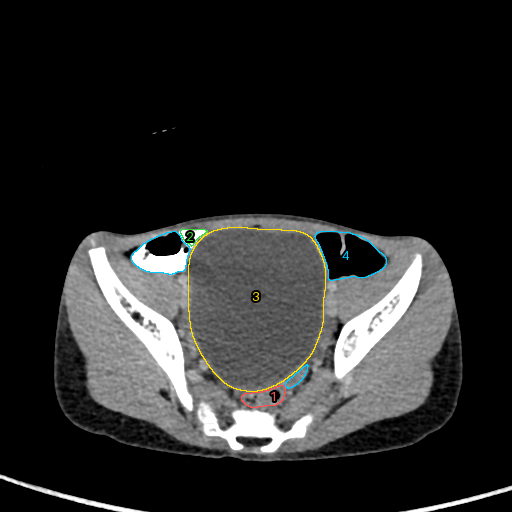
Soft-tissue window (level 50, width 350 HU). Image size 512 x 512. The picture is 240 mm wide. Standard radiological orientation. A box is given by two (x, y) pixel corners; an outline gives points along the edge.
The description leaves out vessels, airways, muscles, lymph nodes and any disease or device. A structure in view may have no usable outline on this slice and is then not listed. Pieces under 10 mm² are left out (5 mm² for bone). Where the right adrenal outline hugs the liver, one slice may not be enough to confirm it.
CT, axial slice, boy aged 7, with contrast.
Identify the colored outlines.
1: rectum
2: small intestine
3: urinary bladder
4: large intestine
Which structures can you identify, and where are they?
| Organ or tissue | Where |
|---|---|
| Small intestine | (180, 229)-(207, 246) |
| Large intestine | (131, 231)-(190, 274); (285, 364)-(308, 388); outline (319, 231) (350, 232) (365, 238) (385, 256) (385, 266) (366, 277) (351, 276) (329, 280) (324, 257) (314, 236) |
| Urinary bladder | outline (227, 227) (303, 232) (317, 245) (325, 267) (323, 322) (312, 353) (283, 381) (257, 391) (240, 390) (224, 383) (201, 355) (190, 328) (190, 254) (204, 235) |
| Rectum | (241, 385)-(285, 407) |
| Bones | outline (100, 247) (104, 249) (110, 267) (124, 287) (138, 301) (172, 324) (182, 349) (185, 385) (191, 397) (191, 409) (182, 403) (168, 375) (144, 343) (108, 303) (96, 278) (89, 254) (91, 249); outline (202, 404) (207, 406) (214, 415) (217, 426) (222, 431) (228, 430) (236, 423) (233, 414) (236, 411) (242, 410) (268, 414) (273, 419) (273, 425) (283, 433) (288, 432) (297, 421) (305, 416) (310, 416) (311, 420) (306, 425) (305, 433) (302, 437) (289, 437) (283, 440) (273, 451) (262, 451) (261, 449) (272, 441) (271, 437) (256, 435) (237, 435) (235, 440) (242, 447) (240, 449) (233, 449) (225, 438) (205, 433) (204, 423) (198, 414); outline (417, 255) (421, 259) (421, 272) (416, 291) (409, 305) (366, 354) (343, 376) (338, 377) (335, 373) (334, 353) (343, 327) (384, 298) (401, 279) |
| Skin surface | outline (234, 213) (300, 215) (371, 235) (417, 237) (436, 250) (451, 279) (462, 346) (461, 388) (455, 408) (442, 426) (416, 443) (390, 451) (308, 461) (251, 462) (134, 447) (87, 431) (66, 416) (54, 388) (54, 339) (64, 278) (80, 243) (97, 232) (147, 233) (197, 218) |